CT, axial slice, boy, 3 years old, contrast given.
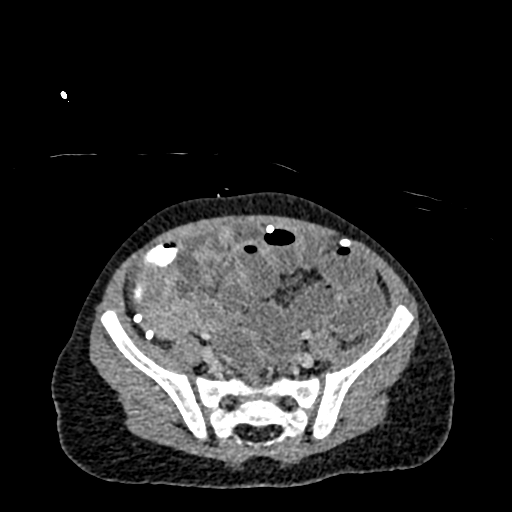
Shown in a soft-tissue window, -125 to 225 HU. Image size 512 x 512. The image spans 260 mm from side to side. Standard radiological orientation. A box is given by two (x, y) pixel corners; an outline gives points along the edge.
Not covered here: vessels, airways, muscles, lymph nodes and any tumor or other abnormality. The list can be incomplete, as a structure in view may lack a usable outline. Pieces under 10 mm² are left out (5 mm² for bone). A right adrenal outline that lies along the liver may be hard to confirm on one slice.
Anatomy:
[{"structure": "small intestine", "location": ["outline (262, 222) (294, 224) (349, 240) (371, 257) (378, 279) (344, 290) (315, 268) (297, 268) (281, 278) (271, 295) (250, 307) (242, 319) (221, 333) (184, 334) (170, 341) (145, 336) (132, 316) (128, 295) (129, 269) (142, 254) (163, 240) (196, 238) (223, 226)"]},
{"structure": "large intestine", "location": ["outline (317, 281) (329, 282) (347, 293) (367, 284) (376, 284) (385, 295) (386, 310) (376, 326) (355, 341) (344, 341) (328, 328) (303, 329) (299, 352) (282, 367) (269, 365) (258, 373) (242, 374) (219, 359) (214, 350) (214, 339) (239, 324) (253, 307) (266, 300) (285, 307) (303, 288)"]},
{"structure": "bones", "location": ["outline (108, 310) (115, 313) (126, 335) (146, 357) (160, 367) (184, 375) (187, 378) (203, 418) (205, 426) (204, 437) (195, 435) (169, 394) (153, 378) (134, 365) (118, 348) (101, 320) (101, 317)", "outline (198, 378) (203, 378) (210, 381) (226, 382) (236, 380) (249, 388) (252, 392) (246, 394) (243, 394) (241, 392) (237, 394) (228, 392) (219, 398) (217, 406) (215, 408) (208, 407) (203, 403) (200, 396) (198, 385) (196, 383) (196, 380)", "outline (258, 400) (270, 402) (284, 413) (298, 410) (303, 411) (306, 416) (306, 422) (303, 429) (293, 436) (286, 435) (281, 440) (278, 440) (286, 430) (286, 427) (281, 423) (255, 425) (248, 422) (238, 422) (231, 427) (230, 433) (227, 436) (220, 437) (217, 434) (210, 420) (211, 415) (215, 411) (220, 410) (224, 414) (234, 413) (238, 410) (243, 412) (245, 410) (241, 406) (243, 404)", "outline (283, 379) (300, 382) (317, 379) (319, 387) (317, 390) (317, 394) (311, 405) (307, 408) (302, 407) (297, 400) (290, 394) (268, 394) (266, 391) (264, 391) (266, 388) (269, 388) (276, 382) (279, 382)", "outline (400, 305) (405, 307) (411, 314) (411, 321) (401, 335) (359, 373) (344, 394) (336, 419) (329, 432) (321, 438) (316, 437) (314, 435) (314, 425) (324, 394) (326, 375) (350, 366) (367, 353) (381, 338)"]},
{"structure": "skin surface", "location": ["outline (253, 192) (292, 194) (327, 208) (372, 237) (409, 273) (439, 323) (453, 361) (453, 412) (443, 445) (431, 458) (414, 467) (345, 474) (292, 487) (212, 489) (133, 484) (101, 479) (84, 471) (66, 455) (60, 444) (52, 377) (58, 357) (96, 278) (123, 241) (160, 210) (195, 198)"]}]